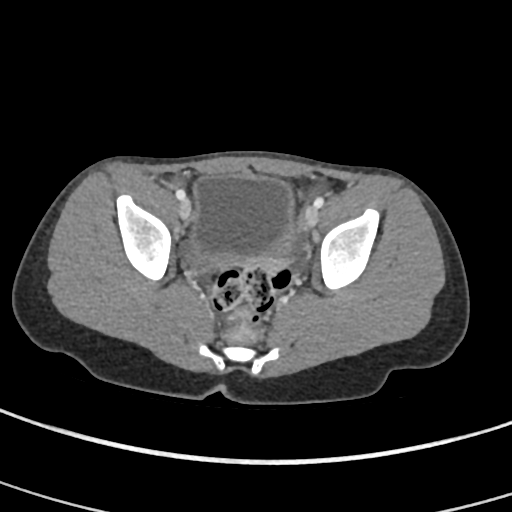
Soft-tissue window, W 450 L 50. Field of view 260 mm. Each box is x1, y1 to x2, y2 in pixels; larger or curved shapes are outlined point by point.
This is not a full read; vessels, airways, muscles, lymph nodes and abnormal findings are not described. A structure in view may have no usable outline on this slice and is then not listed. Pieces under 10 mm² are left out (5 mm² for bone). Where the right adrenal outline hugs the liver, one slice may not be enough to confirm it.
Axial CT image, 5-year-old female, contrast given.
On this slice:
| Organ or tissue | Where |
|---|---|
| Large intestine | x1=172 y1=174 x2=188 y2=187; outline [251, 261, 258, 261, 262, 268, 267, 269, 287, 266, 294, 274, 291, 287, 282, 293, 276, 299, 273, 308, 268, 309, 262, 316, 247, 304, 237, 305, 227, 312, 214, 310, 211, 305, 213, 287, 211, 273, 223, 265]; outline [305, 202, 307, 202, 307, 207, 305, 211, 303, 224, 297, 236, 293, 250, 288, 255, 276, 257, 275, 255, 284, 249, 290, 242, 294, 233, 298, 213] |
| Gonads (ovaries) | x1=184 y1=251 x2=200 y2=266; x1=292 y1=258 x2=309 y2=272 |
| Urinary bladder | outline [230, 174, 274, 178, 291, 188, 294, 196, 293, 227, 287, 243, 280, 250, 255, 259, 229, 262, 208, 262, 197, 251, 192, 239, 196, 207, 194, 182, 205, 176] |
| Rectum | outline [243, 305, 251, 308, 259, 316, 262, 324, 261, 337, 258, 341, 251, 344, 229, 345, 224, 340, 222, 334, 224, 324, 230, 314, 239, 306] |
| Uterus and cervix | x1=261 y1=258 x2=286 y2=267 |
| Bones | outline [121, 195, 130, 196, 138, 207, 161, 221, 169, 232, 168, 262, 163, 275, 159, 279, 153, 280, 145, 276, 133, 266, 126, 255, 117, 213, 117, 199]; outline [202, 345, 205, 346, 211, 353, 221, 358, 224, 364, 222, 369, 219, 368, 211, 357, 200, 353, 200, 346]; x1=224 y1=347 x2=254 y2=361; x1=252 y1=348 x2=278 y2=373; outline [369, 208, 378, 213, 378, 224, 365, 267, 353, 281, 339, 288, 331, 289, 324, 282, 321, 270, 322, 242, 335, 227, 361, 216] |
| Skin surface | outline [241, 150, 280, 152, 336, 164, 384, 168, 417, 185, 445, 219, 465, 269, 469, 317, 456, 349, 435, 365, 393, 374, 377, 391, 359, 399, 302, 405, 249, 405, 221, 397, 176, 398, 108, 383, 69, 357, 46, 350, 28, 337, 12, 306, 16, 272, 42, 217, 75, 176, 92, 164, 115, 156, 178, 157] |